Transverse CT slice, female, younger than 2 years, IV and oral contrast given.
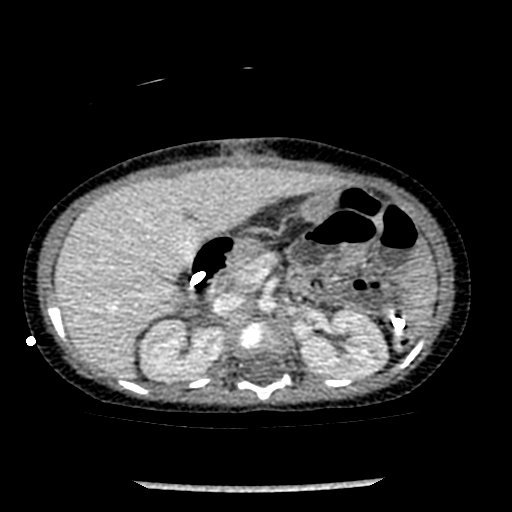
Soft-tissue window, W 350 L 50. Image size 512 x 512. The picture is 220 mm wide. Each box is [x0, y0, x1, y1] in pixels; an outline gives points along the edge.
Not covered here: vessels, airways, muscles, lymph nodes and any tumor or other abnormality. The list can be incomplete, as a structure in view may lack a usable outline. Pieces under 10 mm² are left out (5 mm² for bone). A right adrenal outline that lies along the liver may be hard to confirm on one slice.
Outlined structures:
The spinal canal is at [242, 351, 281, 388]. The liver is at outline 226,166 328,174 350,178 353,182 277,201 237,225 207,236 175,277 183,297 181,307 175,313 150,322 139,334 135,343 137,376 126,379 96,368 73,346 55,297 56,263 74,221 92,201 117,188 179,177 192,170; 48.5 cm². Stomach: [233, 234, 267, 264]; 1.5 cm². Pancreas: outline 271,250 275,250 280,254 281,262 278,264 261,267 252,273 249,282 258,291 256,293 242,294 233,291 228,287 228,278 236,268 250,263 264,253; 1.9 cm². Duodenum at outline 221,232 227,232 233,236 232,258 236,265 226,277 228,290 215,295 208,305 192,306 188,304 185,297 186,269 201,243 209,236; 5.0 cm². The small intestine is at outline 350,186 363,188 383,200 401,205 427,243 435,266 437,287 431,318 419,339 413,331 396,333 387,330 367,311 315,302 294,293 288,286 286,247 306,227 327,217 336,206 340,190; 28.1 cm². Large intestine at [299, 189, 338, 222]; [392, 333, 415, 353]; 2.4 cm². The right kidney is at outline 167,319 180,320 189,330 199,330 211,325 219,326 223,330 225,339 221,351 209,369 199,377 182,382 162,383 148,380 142,375 138,356 140,342 151,326; 8.0 cm². Left kidney at outline 341,309 369,315 381,331 389,350 387,363 361,379 325,379 316,375 305,364 292,330 292,322 303,319 317,334 343,353 346,340 334,332 330,323 333,314; 8.7 cm². The bones are at [48, 308, 64, 337]; [120, 380, 147, 393]; [190, 378, 208, 387]; outline 285,375 289,377 290,382 280,388 274,389 264,399 260,398 254,390 249,388 240,388 238,386 240,382 245,381 260,388 265,388 275,382 280,381; [241, 324, 261, 347]; [326, 380, 350, 386]; outline 420,342 422,343 422,345 419,351 407,365 404,367 400,367 409,354. The skin surface is at outline 262,136 314,140 375,158 414,178 441,203 460,233 470,271 467,319 445,360 419,386 391,401 353,409 310,412 179,414 144,411 104,403 65,380 33,344 23,302 26,252 46,214 91,176 134,156 194,141.